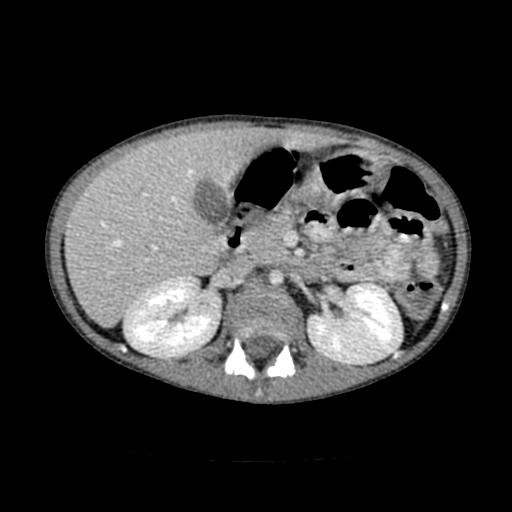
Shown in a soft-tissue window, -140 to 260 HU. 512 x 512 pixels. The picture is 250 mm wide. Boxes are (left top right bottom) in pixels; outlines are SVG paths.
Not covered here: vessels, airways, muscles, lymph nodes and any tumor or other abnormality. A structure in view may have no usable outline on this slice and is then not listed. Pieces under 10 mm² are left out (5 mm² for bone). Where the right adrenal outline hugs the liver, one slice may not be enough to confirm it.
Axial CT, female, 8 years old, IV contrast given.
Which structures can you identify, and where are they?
Spinal canal: outline M255 335H266L273 338L276 342V349L274 353L264 358L251 357L246 351L245 343L248 339Z
Liver: outline M224 128L293 131L342 141L312 148H298L278 141L264 143L243 161L228 184L208 172L200 173L191 186L190 206L193 213L224 240L216 265L208 272L181 273L156 279L137 291L113 324L97 322L83 308L68 275L65 231L75 201L103 170L135 150L193 132Z; 53.6 cm²
Gallbladder: outline M203 174H207L216 179L226 188L229 194V212L220 228L215 227L207 219L200 215L194 208V186L198 178Z; 3.5 cm²
Stomach: outline M344 148H366L379 155L381 174L377 182L370 189L349 195L330 207H303L297 210L288 207L312 164L321 157Z; 9.1 cm²
Pancreas: outline M273 214L287 216L291 220L292 228L280 238L286 253L284 259L277 262H266L248 251L244 238L250 228L257 221Z; 4.0 cm²
Duodenum: outline M244 205L257 207L262 210L264 214L251 222L246 228L243 237L245 251L243 253L229 255L226 252V238L224 235V231L235 213Z; (290 263 322 279); 3.4 cm²
Small intestine: outline M353 196L367 198L384 212L421 222L437 245L439 273L435 277L418 275L401 279L390 289L373 280L334 279L328 271L327 247L305 236L299 221L301 215L309 210L328 211Z; 20.2 cm²
Large intestine: outline M272 145L301 152L303 160L295 183L277 207L269 212L254 203L238 200L232 192V186L248 161L259 150Z; outline M392 159L411 166L429 184L443 208L445 214L444 227L436 230L430 229L421 219L396 211L384 202L379 189L385 173V163Z; outline M418 278L432 279L441 285V291L432 310L421 322H415L401 306L394 295L396 287L401 282Z; 17.7 cm²
Right kidney: outline M179 276L195 277L203 289L219 293L221 314L214 334L203 346L180 357H156L137 350L123 333V319L128 308L144 288Z; 14.9 cm²
Left kidney: outline M361 282H373L390 296L402 321L403 340L395 351L372 363H344L325 356L312 345L307 332V320L314 312L335 319L344 318L349 312L346 291Z; 13.0 cm²
Bones: outline M236 340L244 353L245 361L254 372L250 378L243 374H235L233 372L227 373L225 370V364L234 349Z; outline M285 347H287L291 357L294 372L291 375H287L285 377L271 376L268 373V369L269 367L275 364L277 357Z; (442 304 447 309)
Skin surface: outline M212 114L306 118L353 126L405 147L441 175L456 195L467 219L471 258L465 291L455 317L426 354L389 377L347 393L300 403L256 404L196 393L153 379L112 361L78 334L54 298L45 263L46 225L62 186L87 161L129 136L168 122Z